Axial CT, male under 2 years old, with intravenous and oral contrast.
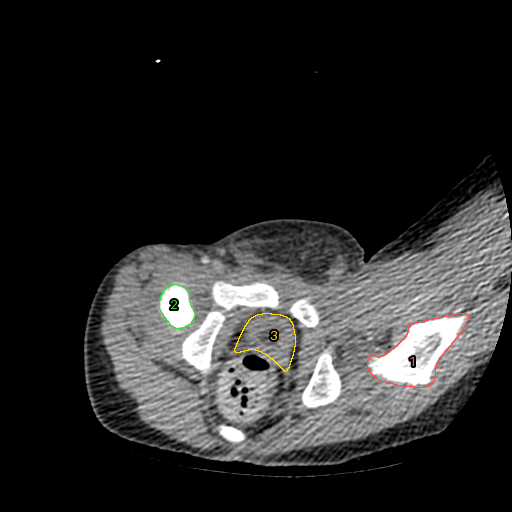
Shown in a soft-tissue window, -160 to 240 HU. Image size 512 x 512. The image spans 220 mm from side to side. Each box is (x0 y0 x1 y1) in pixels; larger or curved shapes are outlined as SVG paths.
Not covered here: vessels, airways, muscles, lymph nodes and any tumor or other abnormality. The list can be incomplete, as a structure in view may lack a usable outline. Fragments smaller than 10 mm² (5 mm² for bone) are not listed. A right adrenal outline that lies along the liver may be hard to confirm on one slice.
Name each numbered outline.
1: left proximal femur
2: right femoral head
3: urinary bladder
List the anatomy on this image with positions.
Right femoral head at outline M172 284L181 285L187 289L189 294V301L195 313L191 323L182 328H175L171 326L159 309V300L163 290Z. Rectum at outline M244 352H254L268 359L275 367L278 379L275 393L266 413L251 425L239 426L226 420L218 411L215 386L224 363Z. Urinary bladder at outline M262 313L286 316L293 324L295 346L289 367L286 371L260 351L254 349L240 352L234 351L238 338L248 320Z. Left proximal femur: outline M457 313H466L467 321L439 358L434 380L430 385L414 387L388 383L375 378L368 370L369 356L373 354L378 357L392 349L406 335L410 324Z. The other bones are at outline M211 312H219L224 318L215 335L211 347L209 367L203 370L197 368L183 357L182 345L185 340L201 326Z; outline M217 283L229 284L232 286H250L257 283L266 284L277 293V304L273 307L268 305L249 306L235 304L227 309L219 304L214 298L213 288Z; (220 426 243 441); (291 300 318 326); outline M325 353L330 356L331 365L338 375L340 382L339 393L332 401L325 404L307 406L303 402L302 395L314 374V370L319 358Z. Skin surface at outline M482 162L490 163L495 171L509 223L511 268L507 296L499 331L487 361L471 390L438 431L390 449L349 459L309 465H262L209 459L156 443L135 441L116 433L100 420L88 388L86 330L90 309L102 281L110 271L122 265L126 256L140 248L158 244L210 245L249 226L297 220L328 224L344 230L359 245L363 257L369 260L387 249Z.